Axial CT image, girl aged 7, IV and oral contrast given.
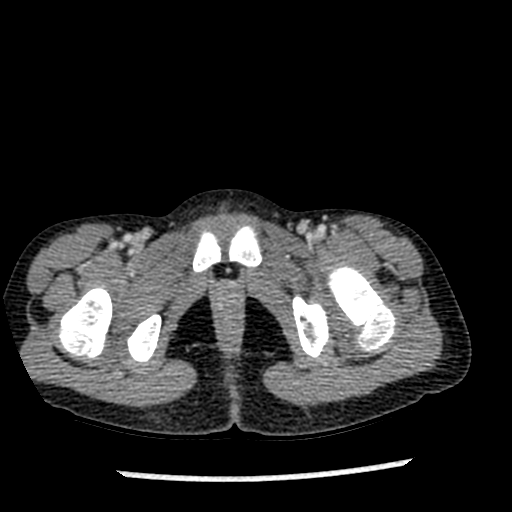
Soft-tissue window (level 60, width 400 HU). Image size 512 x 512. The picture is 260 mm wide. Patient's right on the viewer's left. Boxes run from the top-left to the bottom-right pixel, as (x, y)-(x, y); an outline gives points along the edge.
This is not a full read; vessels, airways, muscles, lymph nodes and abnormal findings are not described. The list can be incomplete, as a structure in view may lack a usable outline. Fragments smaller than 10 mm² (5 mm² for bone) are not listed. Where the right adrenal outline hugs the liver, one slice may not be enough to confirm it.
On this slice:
- Right proximal femur: outline (94, 289) (102, 289) (108, 294) (111, 303) (111, 317) (100, 354) (95, 357) (84, 357) (70, 353) (64, 348) (60, 338) (60, 323) (62, 317) (87, 293)
- Left proximal femur: outline (340, 268) (350, 268) (359, 273) (393, 315) (393, 331) (390, 337) (378, 347) (365, 349) (358, 345) (362, 329) (350, 320) (334, 296) (330, 277) (336, 269)
- Other bones: (127, 314)-(161, 361); (193, 232)-(220, 271); (229, 226)-(261, 266); (292, 296)-(328, 357)
- Skin surface: outline (216, 189) (246, 190) (296, 210) (342, 208) (372, 212) (397, 220) (415, 231) (437, 258) (465, 320) (471, 354) (463, 378) (444, 391) (376, 419) (335, 431) (294, 437) (242, 431) (160, 435) (91, 421) (52, 405) (41, 394) (24, 364) (3, 300) (10, 274) (25, 247) (43, 230) (59, 222) (101, 214) (157, 215) (196, 194)